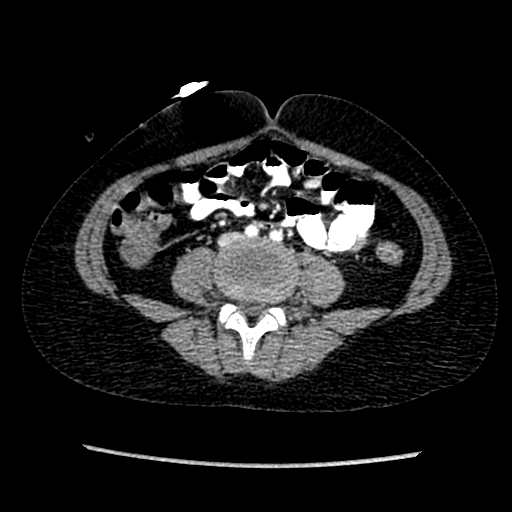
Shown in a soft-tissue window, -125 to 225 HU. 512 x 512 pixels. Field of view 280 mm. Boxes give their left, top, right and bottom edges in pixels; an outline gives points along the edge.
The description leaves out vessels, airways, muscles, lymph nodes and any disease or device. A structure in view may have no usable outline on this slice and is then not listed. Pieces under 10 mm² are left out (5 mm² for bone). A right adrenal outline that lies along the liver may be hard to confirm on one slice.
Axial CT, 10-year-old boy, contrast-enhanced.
On this slice:
- Small bowel: outline (259, 138) (273, 138) (299, 146) (323, 159) (332, 170) (344, 172) (349, 177) (358, 176) (371, 187) (375, 195) (375, 211) (367, 241) (360, 250) (316, 249) (308, 246) (294, 227) (277, 225) (284, 215) (286, 196) (296, 195) (316, 202) (320, 189) (306, 189) (304, 181) (295, 177) (290, 185) (276, 186) (262, 196) (260, 193) (270, 177) (260, 163) (250, 163) (239, 177) (230, 175) (224, 186) (230, 192) (249, 198) (254, 204) (255, 216) (244, 214) (238, 217) (219, 207) (204, 218) (191, 217) (192, 205) (185, 202) (180, 193) (179, 171) (185, 168) (202, 170) (222, 162); left=255, top=220, right=274, bottom=230
- Large bowel: outline (155, 182) (176, 184) (181, 198) (173, 211) (172, 220) (160, 236) (157, 258) (149, 265) (135, 268) (121, 258) (119, 251) (121, 240) (110, 231) (110, 217) (118, 202) (127, 193) (144, 190); outline (378, 240) (386, 240) (398, 244) (403, 251) (403, 257) (401, 261) (391, 266) (383, 263) (378, 258) (375, 252) (375, 244)
- Bone: left=181, top=87, right=196, bottom=96; outline (228, 304) (235, 306) (236, 308) (232, 313) (238, 313) (244, 319) (246, 325) (249, 328) (255, 327) (266, 314) (271, 316) (272, 314) (269, 311) (271, 308) (279, 308) (284, 315) (285, 321) (283, 324) (279, 323) (274, 330) (265, 331) (255, 343) (251, 357) (246, 359) (244, 356) (244, 343) (239, 332) (233, 328) (226, 327) (226, 323) (220, 320) (220, 312) (222, 308)
- Body surface (skin): outline (205, 79) (211, 82) (199, 92) (210, 89) (247, 92) (272, 107) (301, 94) (323, 94) (348, 100) (384, 120) (426, 157) (475, 222) (495, 275) (495, 331) (487, 354) (473, 373) (451, 387) (390, 407) (342, 413) (282, 413) (231, 407) (164, 405) (118, 397) (72, 381) (45, 360) (28, 333) (21, 304) (24, 264) (38, 229) (63, 192) (95, 160) (170, 104) (173, 101) (167, 99) (181, 85)